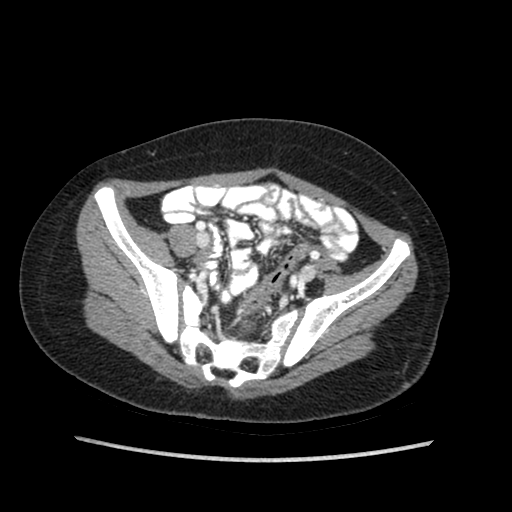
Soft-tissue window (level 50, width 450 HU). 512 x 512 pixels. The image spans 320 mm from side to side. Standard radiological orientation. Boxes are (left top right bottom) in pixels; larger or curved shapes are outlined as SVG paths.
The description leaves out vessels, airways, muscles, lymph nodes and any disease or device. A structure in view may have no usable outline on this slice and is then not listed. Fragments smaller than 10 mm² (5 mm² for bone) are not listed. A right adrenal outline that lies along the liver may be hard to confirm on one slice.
Axial CT image, girl aged 10, with intravenous and oral contrast.
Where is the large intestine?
Outline M303 242L309 243L310 245L307 254L301 261L293 266L282 287L273 294L270 302L256 313L248 315L240 313L236 306L238 300L253 288L266 274L274 270L283 257L293 247Z.
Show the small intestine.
Outline M267 181L347 210L358 227L357 243L344 261H335L322 251L317 230L289 220L286 223L293 231L291 234L281 237L267 255L259 252L251 255L258 268L257 281L229 302L222 303L209 286L205 263L214 239L204 220L198 216L195 221L187 223L166 222L161 214V200L168 192L186 185L240 187Z.
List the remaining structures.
Rectum: (238 318 255 335)
Skeleton: outline M103 187L113 190L119 216L134 243L153 262L171 270L176 275L177 338L171 342L167 341L158 329L149 296L142 291L146 289L140 273L107 228L94 197L96 192Z; outline M187 285L201 305L197 316V327L215 344L225 339L248 345H265L272 338L273 323L294 310L297 312V318L280 346V358L264 378L245 380L234 387L229 381L237 375L236 370L211 365L209 370L214 378L207 379L202 366L211 364L214 358L210 348L201 342L194 350L195 364L186 362L180 334L186 326L183 318L182 292Z with a hole M251 357L258 364L254 373L246 372L240 367L245 358Z; outline M397 239L407 244L409 254L391 275L373 293L337 316L299 360L291 365H285L283 361L285 353L304 316L307 305L316 298L345 291L369 277L387 258Z
Outer skin contour: outline M237 118L311 122L361 140L403 174L435 218L449 262L447 303L426 370L412 387L389 403L359 415L299 424L238 423L154 413L108 397L82 383L52 361L28 330L19 297L22 254L34 224L60 190L82 169L105 156L184 128Z